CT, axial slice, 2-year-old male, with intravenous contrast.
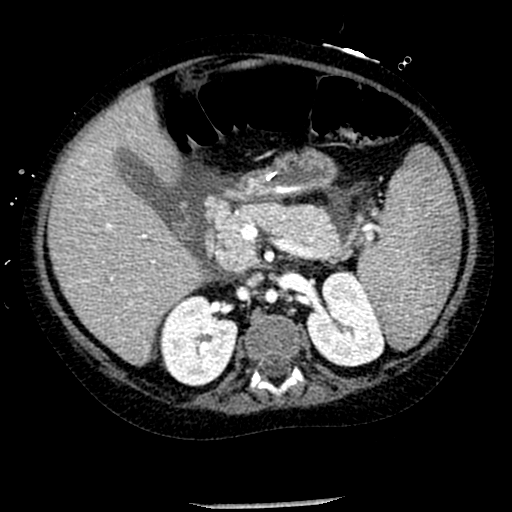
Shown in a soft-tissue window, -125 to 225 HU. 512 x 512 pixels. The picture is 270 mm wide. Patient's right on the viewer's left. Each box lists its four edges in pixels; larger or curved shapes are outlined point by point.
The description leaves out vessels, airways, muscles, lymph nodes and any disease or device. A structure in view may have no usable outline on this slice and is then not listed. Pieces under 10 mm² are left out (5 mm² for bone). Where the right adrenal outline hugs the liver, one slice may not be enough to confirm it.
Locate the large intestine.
Outline (271, 68) (307, 71) (317, 77) (343, 76) (376, 88) (405, 106) (410, 117) (409, 127) (392, 141) (372, 145) (318, 135) (308, 121) (301, 130) (287, 132) (247, 126) (232, 129) (211, 145) (198, 145) (188, 157) (183, 158) (176, 152) (163, 128) (168, 100) (192, 96) (203, 84) (220, 79) (227, 73).
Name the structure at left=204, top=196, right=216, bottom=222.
Duodenum.
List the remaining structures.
Spinal canal: left=261, top=353, right=288, bottom=378
Liver: outline (147, 85) (153, 90) (161, 131) (178, 159) (181, 175) (174, 182) (164, 180) (136, 151) (126, 146) (115, 148) (115, 167) (130, 190) (157, 214) (186, 251) (220, 279) (204, 283) (183, 295) (163, 314) (153, 334) (148, 361) (136, 366) (102, 343) (76, 314) (50, 261) (47, 224) (56, 184) (75, 147) (112, 107); outline (249, 59) (261, 59) (264, 60) (266, 63) (260, 67) (252, 69) (228, 72) (216, 71) (222, 66)
Gallbladder: left=172, top=221, right=190, bottom=239
Spleen: outline (419, 143) (436, 152) (449, 175) (459, 215) (460, 254) (453, 283) (434, 321) (415, 345) (399, 350) (388, 342) (358, 276) (357, 266) (362, 251) (380, 238) (379, 220) (392, 175) (403, 164) (410, 149)
Stomach: outline (302, 146) (316, 148) (334, 161) (337, 174) (329, 185) (279, 199) (233, 200) (221, 195) (222, 186) (227, 181) (270, 166) (278, 155)
Pancreas: outline (258, 202) (322, 207) (335, 224) (340, 240) (352, 249) (351, 256) (342, 261) (316, 247) (271, 235) (254, 222) (249, 222) (241, 229) (240, 234) (245, 240) (252, 241) (259, 262) (239, 271) (225, 270) (214, 254) (217, 234) (225, 220) (237, 209)
Right kidney: outline (194, 295) (207, 300) (214, 320) (231, 320) (237, 326) (233, 350) (225, 368) (213, 380) (197, 386) (183, 383) (168, 372) (160, 347) (166, 318) (180, 302)
Left kidney: outline (337, 272) (351, 274) (357, 279) (371, 305) (384, 339) (382, 353) (372, 361) (357, 366) (339, 366) (328, 360) (317, 350) (307, 329) (307, 317) (311, 312) (315, 312) (323, 316) (347, 344) (356, 343) (356, 326) (335, 317) (322, 294) (324, 280)
Bones: left=252, top=372, right=277, bottom=391; left=280, top=369, right=301, bottom=391
Skin surface: outline (240, 33) (329, 42) (365, 54) (396, 72) (452, 127) (483, 183) (494, 234) (493, 271) (485, 307) (465, 349) (446, 375) (423, 398) (390, 417) (360, 425) (287, 428) (208, 441) (157, 435) (120, 418) (86, 390) (55, 352) (30, 307) (19, 263) (22, 213) (40, 164) (70, 119) (111, 79) (147, 56) (195, 38)